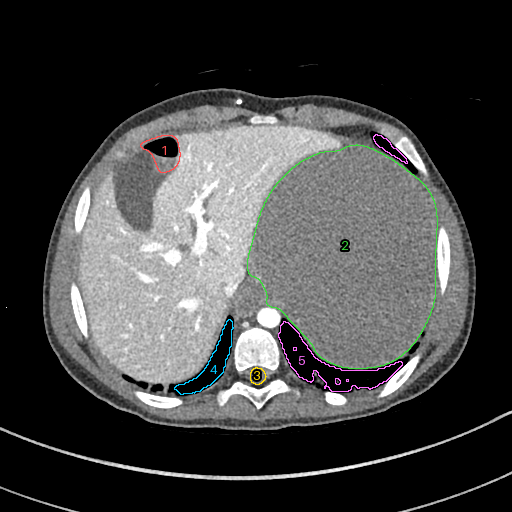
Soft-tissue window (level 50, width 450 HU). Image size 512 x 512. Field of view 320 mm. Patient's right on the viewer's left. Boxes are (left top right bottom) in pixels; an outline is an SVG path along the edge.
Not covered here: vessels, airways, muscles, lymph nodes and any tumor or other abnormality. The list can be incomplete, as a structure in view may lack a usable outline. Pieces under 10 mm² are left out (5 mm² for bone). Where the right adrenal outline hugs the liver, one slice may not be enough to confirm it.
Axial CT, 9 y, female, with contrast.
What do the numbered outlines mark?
1: large intestine
2: stomach
3: spinal canal
4: right lung
5: left lung
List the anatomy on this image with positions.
Liver: outline M256 126H293L315 130L335 138L339 147L320 149L301 157L278 177L266 193L251 233L244 275L223 288L228 298L213 344L200 369L186 379L165 383L141 380L122 372L105 357L93 338L80 279L82 237L100 182L108 174L111 176L113 199L119 216L133 231L147 234L154 228L156 194L181 161L182 148L178 136Z; about 132.1 cm² on this slice. Gallbladder at outline M142 151L150 156L154 165L151 202L152 227L145 232L132 228L123 218L116 203L113 185L114 175L119 165L131 154Z; about 10.3 cm² on this slice. The large intestine is at (140 135 180 172); about 4.0 cm² on this slice. Right lung at outline M228 319L232 321L233 328L231 330V346L229 348V354L225 360L223 372L210 385L204 387L200 391L180 394L174 389V387L178 384H183L195 378L204 369L212 353L216 349V345L222 333V329Z; about 5.2 cm² on this slice. The esophagus is at (232 278 264 316); about 3.7 cm² on this slice. Stomach at outline M356 144L384 154L418 178L430 192L437 216L435 298L427 322L415 342L401 356L384 365L367 368L341 367L321 358L279 309L267 305L262 284L247 270L258 217L276 183L292 167L314 154Z; about 126.4 cm² on this slice. The spinal canal is at (250 367 266 384). The left lung is at outline M283 321L288 322L299 333L316 358L330 366L342 370H376L398 361H401L402 365L386 381L370 389L367 387L357 388L353 385L348 391H331L327 386L324 388L326 383L315 370L312 374L313 380L310 382L299 377L290 366L278 337L280 325Z; outline M375 134L381 135L384 138H386L391 145L394 148H396L406 158L407 163L401 161L381 147H379L373 139V136Z; about 12.5 cm² on this slice. The skeleton is at outline M72 285H74L78 289L82 300L87 322L86 336L82 333L79 328L73 312L71 303Z; outline M87 188L89 190L90 199L89 207L82 228L77 232L75 229L74 222L75 212L78 202Z; outline M136 392H143L152 395L177 398L181 401V403L170 408H160L145 403L137 396Z; outline M275 380L282 381L287 386L288 389L284 392L276 393L269 397L263 402L259 408L254 404L249 397L240 393L231 394L222 405L220 404V394L228 390L236 382H240L244 385L256 389H261Z; (234 328 278 371); (251 116 275 123); (326 392 345 405); outline M416 356H418L417 362L407 379L391 393L381 396L380 394L389 380L411 359Z; outline M403 137H405L412 145L423 164L425 172L419 169L396 146V144Z; (437 228 450 292). The outer skin contour is at outline M210 88L242 90L274 98L322 95L352 100L394 117L420 142L457 203L469 234L475 264V302L467 342L455 363L425 392L379 415L328 425L291 427L270 433L178 428L156 425L112 407L77 382L62 365L46 334L42 289L50 237L70 188L99 146L129 117L173 96Z.